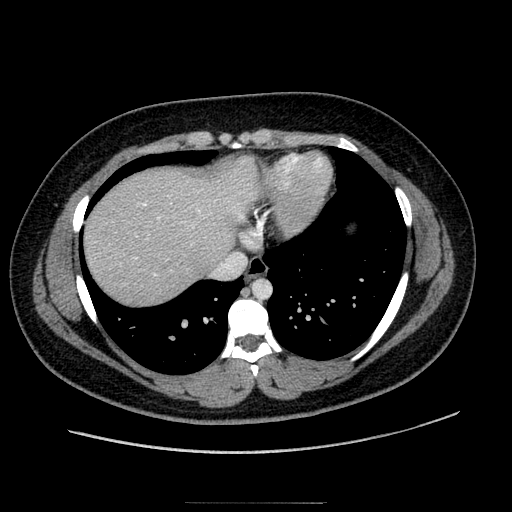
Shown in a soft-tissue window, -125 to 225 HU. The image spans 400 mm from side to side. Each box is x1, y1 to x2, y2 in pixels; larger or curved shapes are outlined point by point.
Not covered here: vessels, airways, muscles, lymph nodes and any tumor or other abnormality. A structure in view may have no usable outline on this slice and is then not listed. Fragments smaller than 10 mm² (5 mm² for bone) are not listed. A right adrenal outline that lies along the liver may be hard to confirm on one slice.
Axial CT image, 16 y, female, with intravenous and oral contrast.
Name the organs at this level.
Spinal canal, right lung, left lung, heart, esophagus and liver.
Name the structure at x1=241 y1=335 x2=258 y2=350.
Spinal canal.
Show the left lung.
Outline [332, 147, 358, 156, 390, 188, 405, 225, 405, 249, 397, 284, 373, 330, 346, 353, 328, 359, 314, 359, 285, 347, 272, 330, 268, 302, 274, 286, 268, 278, 270, 268, 264, 256, 301, 236, 315, 223, 338, 191, 338, 171, 330, 152] with a hole [351, 215, 362, 220, 362, 230, 355, 239, 345, 242, 337, 235, 337, 227, 341, 219] with a hole [331, 297, 336, 302, 328, 307, 325, 303] with a hole [298, 302, 302, 308, 299, 314, 295, 310] with a hole [307, 313, 312, 316, 308, 322, 304, 319] with a hole [318, 314, 326, 320, 328, 326, 319, 320].
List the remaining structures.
- Right lung: outline [85, 269, 110, 300, 125, 308, 161, 306, 201, 280, 235, 282, 241, 279, 243, 285, 227, 308, 225, 341, 217, 355, 195, 371, 163, 373, 137, 361, 112, 338, 96, 312, 84, 278] with a hole [204, 315, 212, 315, 217, 323, 206, 325, 201, 320] with a hole [182, 317, 189, 322, 184, 330, 179, 326] with a hole [172, 333, 176, 337, 173, 342, 166, 337]; outline [203, 150, 212, 150, 214, 154, 202, 163, 193, 163, 190, 161, 171, 161, 162, 165, 148, 165, 138, 171, 134, 171, 122, 177, 105, 191, 95, 202, 92, 202, 94, 195, 100, 187, 117, 170, 133, 160, 141, 158, 143, 156, 148, 156, 150, 154, 169, 154, 171, 152, 192, 151, 200, 152]
- Heart: outline [308, 148, 319, 149, 329, 157, 333, 166, 333, 185, 325, 205, 312, 222, 293, 237, 283, 239, 275, 230, 266, 207, 260, 181, 261, 165, 270, 157]
- Esophagus: x1=244 y1=256 x2=267 y2=281
- Liver: outline [240, 155, 250, 156, 256, 163, 258, 198, 237, 231, 230, 251, 188, 287, 158, 305, 131, 307, 109, 297, 93, 278, 83, 245, 84, 226, 97, 202, 122, 180, 147, 169, 173, 168, 205, 180, 218, 176]
- Bones: outline [85, 197, 87, 197, 88, 200, 83, 214, 83, 220, 79, 228, 75, 230, 73, 226, 73, 214, 77, 205]; outline [78, 277, 81, 278, 83, 281, 91, 300, 95, 313, 94, 320, 86, 311, 77, 291, 76, 280]; outline [250, 299, 259, 303, 265, 310, 267, 316, 266, 324, 280, 350, 276, 351, 271, 346, 271, 351, 269, 353, 259, 357, 253, 362, 233, 357, 230, 354, 224, 357, 223, 353, 228, 342, 231, 328, 228, 317, 230, 308, 238, 300] with a hole [247, 333, 256, 335, 262, 334, 266, 340, 254, 352, 246, 352, 235, 343, 234, 339]; x1=233 y1=143 x2=239 y2=147; x1=250 y1=365 x2=258 y2=375; x1=338 y1=138 x2=356 y2=150; outline [405, 274, 407, 276, 405, 290, 399, 307, 389, 325, 375, 343, 359, 357, 353, 359, 372, 339, 376, 328, 384, 316, 396, 289, 402, 277]; outline [397, 188, 402, 191, 410, 205, 411, 221, 408, 224, 404, 220, 404, 216, 396, 196]
- Skin surface: outline [264, 92, 323, 92, 368, 104, 413, 133, 449, 173, 467, 205, 475, 237, 475, 275, 471, 297, 450, 342, 429, 366, 390, 391, 319, 415, 253, 425, 193, 425, 157, 419, 105, 403, 61, 380, 30, 347, 16, 318, 10, 293, 9, 266, 14, 237, 45, 176, 78, 139, 125, 112, 176, 100]